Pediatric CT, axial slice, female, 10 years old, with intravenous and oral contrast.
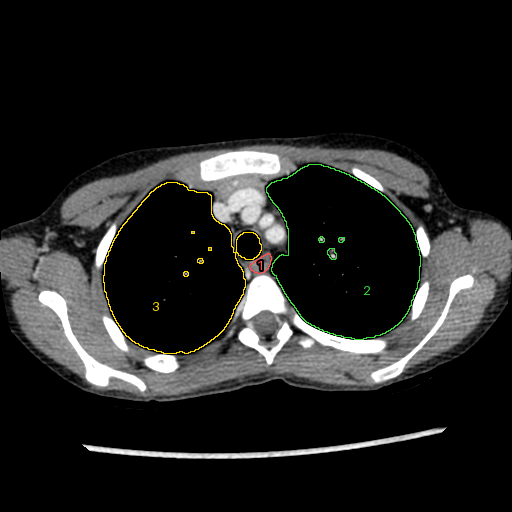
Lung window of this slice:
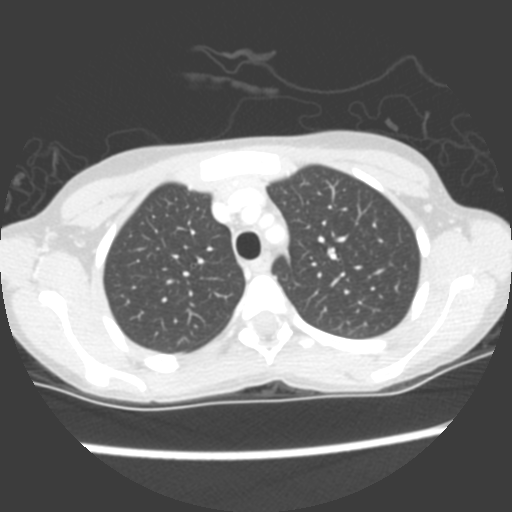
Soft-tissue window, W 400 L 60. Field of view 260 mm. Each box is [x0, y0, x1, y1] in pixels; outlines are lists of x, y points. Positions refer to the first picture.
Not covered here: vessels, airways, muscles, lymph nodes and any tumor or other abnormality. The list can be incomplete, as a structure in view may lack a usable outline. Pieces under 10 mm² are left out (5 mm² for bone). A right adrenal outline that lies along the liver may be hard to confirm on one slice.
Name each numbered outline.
1: esophagus
2: left lung
3: right lung
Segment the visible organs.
- Right lung: outline 166,182 177,182 189,190 211,195 211,213 229,229 234,252 236,239 243,232 255,233 261,244 259,254 253,259 245,259 235,253 245,279 243,294 224,329 188,353 163,353 132,341 116,322 104,291 104,263 114,238 149,193
- Thymus: outline 246,175 260,176 265,183 262,187 241,186 233,189 218,198 215,196 215,193 218,188 224,183 234,178
- Esophagus: [249, 253, 271, 273]
- Vertebral canal: [254, 311, 276, 334]
- Left lung: outline 308,164 334,168 374,188 400,211 413,229 420,255 417,288 405,316 385,333 354,339 311,325 300,316 271,271 274,260 281,254 288,254 288,229 266,187
- Bone: outline 43,291 55,292 64,299 71,331 88,355 100,364 135,376 142,381 145,388 141,390 136,385 112,375 108,377 106,385 97,385 89,381 86,377 86,367 67,338 59,316 49,306 39,300 39,295; [96, 227, 115, 264]; [104, 318, 126, 350]; [146, 354, 176, 372]; [200, 151, 279, 180]; outline 284,324 286,324 289,327 291,333 282,346 275,353 270,363 267,362 265,357 259,351 253,347 246,345 239,338 241,331 245,328 249,328 256,334 258,338 257,343 269,351 279,343 277,335; [241, 276, 284, 319]; outline 295,316 298,316 307,325 332,336 349,340 379,340 383,346 379,351 376,352 355,353 341,350 331,345 324,345 299,327 294,322; [354, 169, 381, 189]; outline 466,275 472,277 473,283 471,286 463,288 456,293 449,304 444,320 435,332 405,363 402,370 397,375 376,381 372,377 372,374 374,372 386,368 405,357 428,334 435,325 446,306 452,282; [412, 284, 428, 318]; [416, 228, 429, 255]
- Body surface (skin): outline 329,132 370,134 410,148 429,164 456,202 486,212 510,226 510,299 485,334 457,358 412,379 370,391 319,391 270,382 218,395 147,403 102,397 73,386 38,360 15,335 1,300 1,229 39,213 79,174 119,154 144,148